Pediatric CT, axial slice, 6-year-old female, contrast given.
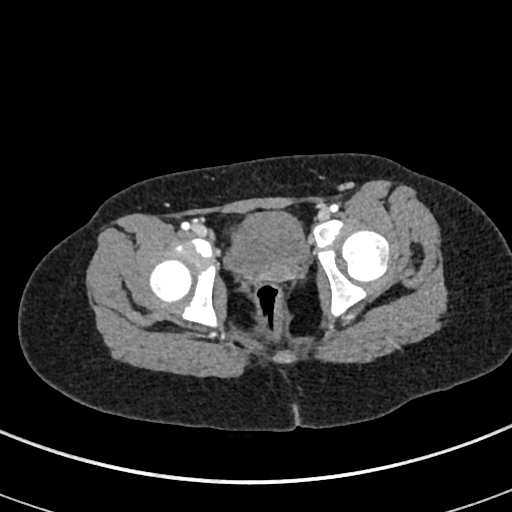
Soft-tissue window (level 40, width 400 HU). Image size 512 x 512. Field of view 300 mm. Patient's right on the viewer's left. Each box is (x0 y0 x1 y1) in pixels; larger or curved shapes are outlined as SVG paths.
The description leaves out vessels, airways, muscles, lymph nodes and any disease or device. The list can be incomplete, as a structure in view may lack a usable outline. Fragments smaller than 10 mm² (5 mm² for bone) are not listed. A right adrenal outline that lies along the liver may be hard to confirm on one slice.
Structures:
| Label | Position |
|---|---|
| Right femoral head | (149 259 191 302); 4.8 cm² |
| Urinary bladder | outline M272 211L290 213L296 219L307 245V259L292 266L275 261L252 274H243L228 268L225 264L226 256L243 219L249 214Z; 13.5 cm² |
| Uterus and cervix | (253 263 296 283); 2.1 cm² |
| Rectum | (254 282 283 341); 5.1 cm² |
| Left femoral head | (342 231 388 281); 6.5 cm² |
| Other bones | (174 246 180 253); outline M210 266H213L215 270L211 290V303L215 315V325H208L197 321H192L186 319L182 315L185 309L190 305L194 296L198 282V277Z; (192 238 211 257); (314 220 342 247); outline M329 250L333 251L334 253V262L338 271L350 283L361 288L365 292V295L361 299L350 305L338 315H334L332 313V294L330 281L318 257V254L320 252Z |
| Skin surface | outline M339 152L381 156L440 180L471 199L495 224L511 249L509 359L477 379L421 397L365 423L340 429L284 432L178 427L110 415L65 397L31 368L18 335V311L24 287L43 257L84 224L110 197L142 180L183 170L274 156Z |